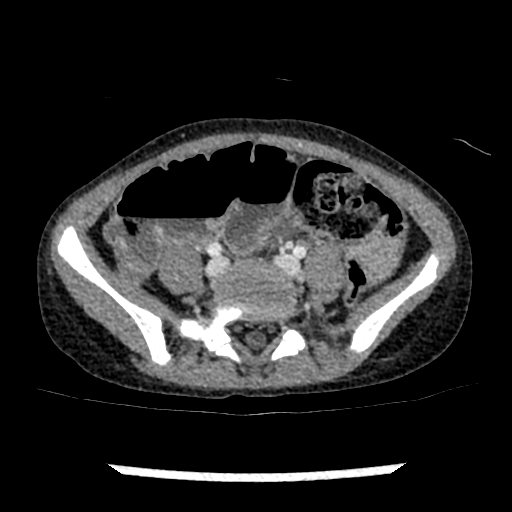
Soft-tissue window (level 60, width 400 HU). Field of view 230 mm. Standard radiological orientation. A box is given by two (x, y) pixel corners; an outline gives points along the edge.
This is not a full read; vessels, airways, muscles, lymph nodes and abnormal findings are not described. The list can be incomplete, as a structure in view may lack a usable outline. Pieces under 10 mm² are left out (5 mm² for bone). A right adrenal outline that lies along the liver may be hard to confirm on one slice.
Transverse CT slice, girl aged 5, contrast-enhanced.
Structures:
The large bowel is at outline (242, 141) (259, 141) (283, 148) (296, 162) (296, 172) (312, 159) (324, 159) (343, 164) (364, 176) (399, 206) (407, 220) (407, 234) (401, 253) (401, 245) (397, 241) (344, 242) (311, 232) (289, 240) (282, 233) (272, 233) (261, 249) (245, 254) (233, 252) (219, 240) (176, 241) (165, 246) (148, 278) (137, 283) (124, 280) (114, 251) (101, 233) (120, 190) (158, 164); outline (347, 254) (350, 254) (355, 258) (375, 280) (375, 283) (364, 291) (359, 302) (351, 308) (347, 308) (344, 305) (342, 299) (342, 294) (346, 288) (344, 260). The small bowel is at outline (379, 241) (387, 241) (399, 244) (398, 253) (401, 256) (401, 261) (397, 271) (389, 279) (382, 283) (378, 283) (376, 278) (354, 254) (344, 250) (348, 244) (368, 244). The bone is at outline (70, 226) (74, 229) (87, 258) (102, 278) (129, 302) (147, 310) (160, 319) (165, 348) (170, 356) (164, 364) (159, 364) (152, 359) (141, 330) (125, 309) (105, 290) (73, 268) (58, 252) (57, 246) (64, 230); outline (230, 307) (241, 310) (241, 314) (238, 317) (228, 321) (223, 326) (224, 331) (230, 338) (228, 343) (238, 357) (238, 361) (228, 356) (218, 355) (214, 351) (210, 350) (202, 339) (194, 339) (184, 335) (180, 330) (183, 320) (195, 321) (205, 329) (212, 323) (217, 315) (218, 308); outline (288, 330) (294, 330) (301, 336) (304, 342) (303, 348) (299, 350) (296, 354) (282, 356) (277, 359) (272, 359) (273, 352) (282, 340) (283, 335); outline (433, 254) (438, 261) (436, 277) (433, 281) (410, 295) (391, 313) (369, 346) (359, 352) (352, 349) (350, 347) (353, 335) (359, 325) (376, 310) (402, 292) (419, 275) (428, 259). Body surface (skin): outline (216, 118) (297, 119) (343, 130) (394, 158) (443, 196) (459, 217) (467, 235) (471, 253) (471, 289) (461, 326) (438, 356) (406, 375) (366, 387) (280, 397) (200, 399) (147, 393) (110, 383) (80, 367) (57, 346) (42, 318) (37, 283) (40, 240) (54, 211) (74, 191) (152, 139) (186, 124).